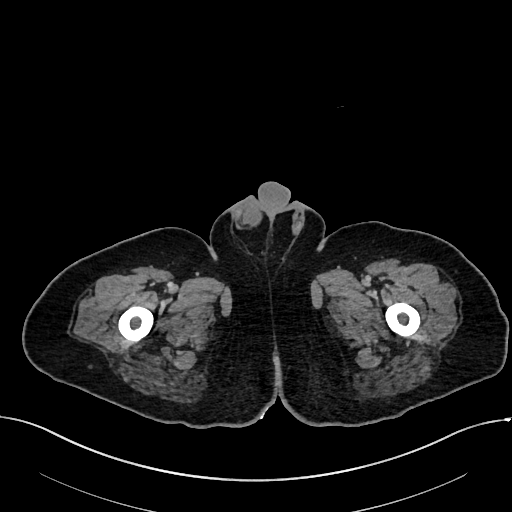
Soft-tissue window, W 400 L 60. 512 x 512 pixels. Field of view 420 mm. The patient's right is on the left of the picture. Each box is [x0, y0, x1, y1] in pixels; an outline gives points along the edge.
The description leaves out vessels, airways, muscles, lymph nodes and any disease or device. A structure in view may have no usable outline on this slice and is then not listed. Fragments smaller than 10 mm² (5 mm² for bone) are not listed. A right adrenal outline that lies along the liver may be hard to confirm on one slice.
Axial CT, boy aged 15, contrast given.
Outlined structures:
Gonad (testis) at outline 250,200 255,203 261,212 261,219 259,223 254,226 250,226 243,221 243,208 246,202. The bones are at outline 134,306 139,306 147,309 153,317 153,322 149,331 143,337 136,341 132,341 125,338 118,328 118,321 122,314; outline 397,303 405,303 411,306 419,315 419,325 417,329 410,335 400,335 393,331 386,321 387,309 391,305. The skin surface is at outline 268,182 280,184 297,201 314,210 329,230 360,222 381,222 425,232 454,246 489,281 510,322 509,351 502,367 486,379 397,417 368,425 310,425 297,419 277,402 248,425 200,428 150,419 57,381 30,362 22,344 24,322 42,291 67,266 113,244 158,228 181,228 206,236 225,210.